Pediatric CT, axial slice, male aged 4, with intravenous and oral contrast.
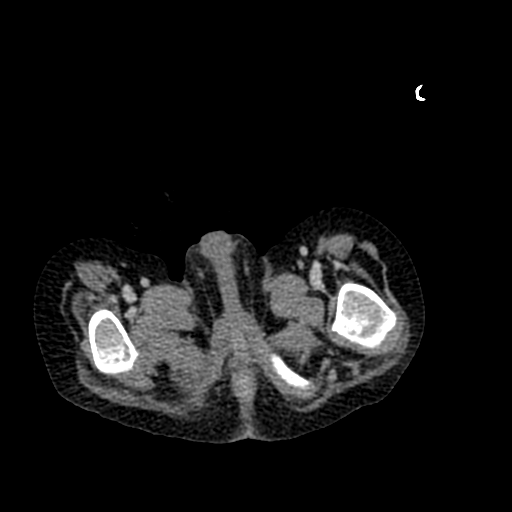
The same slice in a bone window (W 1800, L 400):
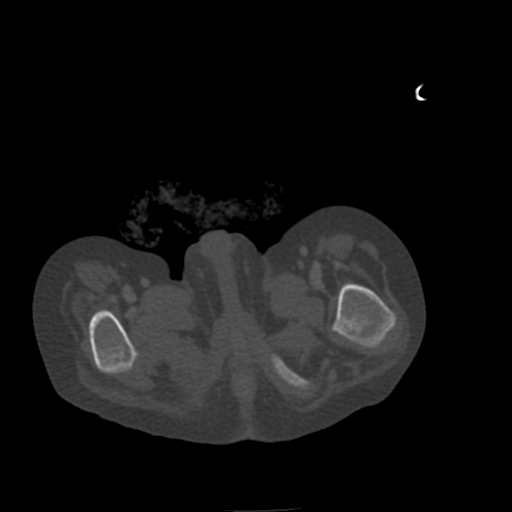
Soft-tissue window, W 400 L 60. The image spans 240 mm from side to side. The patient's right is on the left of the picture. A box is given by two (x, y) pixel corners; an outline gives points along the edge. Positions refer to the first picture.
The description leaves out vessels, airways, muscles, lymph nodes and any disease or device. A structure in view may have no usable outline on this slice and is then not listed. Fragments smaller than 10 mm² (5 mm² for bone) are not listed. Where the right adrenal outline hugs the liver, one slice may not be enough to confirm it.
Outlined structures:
- Rectum: outline (241, 368) (249, 369) (255, 377) (255, 391) (253, 396) (248, 401) (240, 401) (232, 394) (230, 390) (231, 373) (234, 370); area 1.6 cm²
- Upper right femur: outline (102, 309) (113, 314) (135, 350) (132, 364) (127, 369) (118, 373) (101, 370) (94, 359) (89, 337) (89, 324) (96, 312); area 4.7 cm²
- Upper left femur: outline (349, 283) (364, 286) (373, 291) (395, 314) (393, 326) (386, 332) (383, 340) (376, 348) (356, 343) (332, 330) (337, 315) (340, 290) (345, 284); area 6.3 cm²
- Remaining bones: (272, 356)-(307, 387)
- Body surface (skin): outline (332, 207) (359, 210) (386, 226) (407, 251) (419, 279) (424, 303) (421, 339) (403, 374) (381, 399) (330, 425) (297, 437) (207, 443) (157, 435) (117, 423) (70, 402) (53, 384) (36, 337) (33, 301) (44, 266) (65, 245) (83, 238) (107, 238) (147, 251) (169, 265) (177, 266) (194, 243) (211, 230) (228, 230) (259, 246) (268, 246) (304, 218)